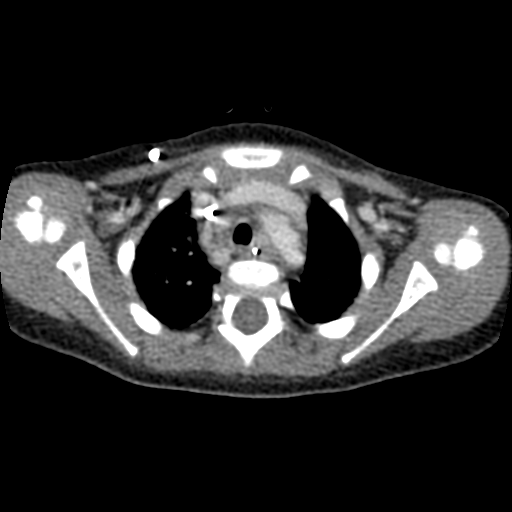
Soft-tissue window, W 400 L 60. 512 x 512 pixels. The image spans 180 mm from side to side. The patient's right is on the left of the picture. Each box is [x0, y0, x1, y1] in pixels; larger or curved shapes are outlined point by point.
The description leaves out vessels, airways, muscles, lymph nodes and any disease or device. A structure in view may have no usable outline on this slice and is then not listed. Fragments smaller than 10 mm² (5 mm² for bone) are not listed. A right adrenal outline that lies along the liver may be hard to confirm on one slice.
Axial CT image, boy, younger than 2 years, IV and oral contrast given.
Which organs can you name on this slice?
Spinal canal, right lung, left lung and esophagus.
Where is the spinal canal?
Outline 247,295 255,295 263,303 268,312 268,320 266,324 257,331 250,334 244,333 232,321 232,315 235,305 241,298.
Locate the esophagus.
At [242, 244, 272, 261].
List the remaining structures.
- Right lung: outline 181,200 185,206 184,213 194,222 195,238 190,236 189,241 196,245 219,275 211,285 209,305 202,315 185,325 173,326 159,319 148,308 138,289 134,267 137,250 153,223 168,207
- Left lung: outline 314,195 319,196 341,218 353,235 360,253 360,286 351,303 338,317 310,323 297,313 290,294 290,284 299,279 306,261 307,212
- Bones: outline 33,196 37,196 41,200 39,212 43,218 42,228 44,230 51,219 58,220 64,225 64,229 57,240 50,242 42,238 38,241 36,240 30,242 24,237 16,226 15,219 19,214 25,211 30,212 33,210 27,202; outline 79,241 84,243 90,283 97,302 111,323 123,337 137,349 136,353 133,355 127,350 113,332 88,297 74,284 68,275 56,265 59,259; [118, 240, 134, 275]; [130, 303, 160, 333]; outline 228,294 240,297 233,308 230,321 231,324 243,334 254,334 268,322 268,313 262,300 263,297 271,297 275,300 280,319 283,323 281,330 258,349 248,364 245,363 237,348 223,336 218,329 218,326 225,322 222,308 224,306 225,297; outline 241,147 274,149 279,150 281,152 281,155 276,163 267,167 244,168 230,165 222,156 222,153 227,149; outline 248,260 265,262 274,266 278,272 277,278 264,287 252,287 236,283 229,276 230,266 236,262; [318, 316, 354, 338]; [330, 198, 347, 220]; outline 416,261 419,262 435,280 437,288 435,290 428,291 405,311 394,317 373,340 347,362 344,362 342,357 345,354 361,346 391,317 400,302 413,264; [362, 254, 378, 289]; outline 470,226 473,226 477,230 477,234 473,237 480,244 483,251 480,260 476,264 466,269 458,269 452,263 446,264 438,261 434,255 436,247 439,244 445,244 452,251 458,240 465,235
- Skin surface: outline 234,121 265,121 297,128 388,168 477,194 510,211 511,272 507,299 510,308 490,345 461,363 356,389 292,397 243,398 135,384 40,347 15,330 1,309 4,299 0,277 0,229 5,206 1,205 1,200 23,168 36,162 83,156